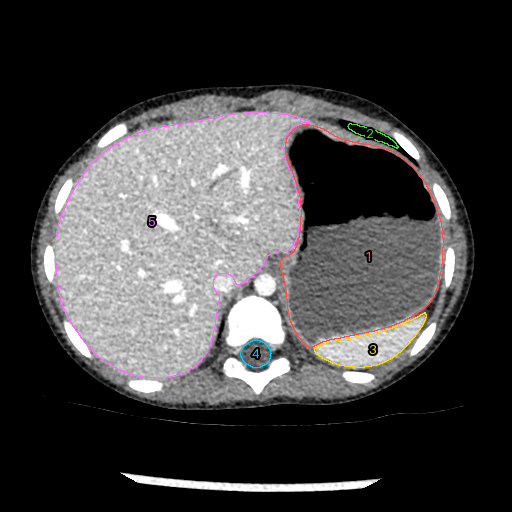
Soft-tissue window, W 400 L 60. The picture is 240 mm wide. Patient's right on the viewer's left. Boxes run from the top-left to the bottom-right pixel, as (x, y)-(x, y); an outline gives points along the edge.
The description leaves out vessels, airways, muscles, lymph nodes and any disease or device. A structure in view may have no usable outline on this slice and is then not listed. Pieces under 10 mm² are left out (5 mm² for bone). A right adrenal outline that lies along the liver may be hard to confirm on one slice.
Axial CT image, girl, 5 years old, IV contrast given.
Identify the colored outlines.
1: stomach
2: left lung
3: spleen
4: spinal canal
5: liver
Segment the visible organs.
- Liver: outline (244, 112) (288, 114) (309, 120) (293, 127) (282, 146) (299, 206) (298, 233) (294, 244) (286, 251) (268, 255) (263, 265) (240, 284) (236, 284) (227, 273) (216, 275) (213, 287) (219, 294) (219, 300) (213, 335) (205, 355) (189, 370) (154, 378) (133, 375) (109, 365) (83, 341) (60, 300) (55, 237) (70, 194) (87, 167) (100, 154) (128, 136) (151, 128)
- Spinal canal: (240, 340)-(271, 367)
- Stomach: outline (302, 124) (323, 128) (345, 140) (386, 148) (403, 157) (431, 193) (443, 238) (437, 288) (424, 308) (394, 325) (330, 339) (312, 347) (306, 346) (292, 327) (280, 269) (280, 260) (294, 250) (298, 241) (301, 215) (300, 197) (285, 154) (285, 142) (289, 133)
- Spleen: outline (424, 312) (426, 314) (425, 320) (415, 336) (400, 352) (382, 363) (364, 367) (344, 366) (332, 363) (314, 351) (316, 346) (325, 342) (382, 331)
- Left lung: outline (349, 123) (357, 124) (360, 126) (376, 130) (392, 139) (398, 147) (396, 148) (381, 141) (377, 141) (355, 133) (348, 128) (347, 126)
- Bones: (43, 245)-(55, 281); (55, 179)-(72, 213); (64, 322)-(90, 357); (98, 124)-(126, 147); (129, 379)-(162, 392); outline (229, 358) (234, 358) (240, 362) (248, 372) (263, 372) (269, 368) (274, 360) (280, 358) (284, 358) (287, 360) (289, 369) (280, 376) (272, 378) (259, 393) (256, 393) (251, 386) (242, 379) (237, 377) (230, 377) (226, 374) (224, 364) (226, 360); (226, 296)-(284, 346); (343, 371)-(373, 383); (394, 133)-(419, 159); (410, 323)-(435, 355); (433, 184)-(450, 218); (444, 248)-(454, 286)
- Skin surface: outline (270, 84) (328, 88) (363, 98) (391, 114) (435, 155) (459, 193) (473, 237) (473, 271) (463, 305) (443, 340) (424, 361) (394, 383) (352, 401) (329, 405) (182, 411) (124, 396) (75, 362) (59, 343) (44, 316) (34, 287) (30, 259) (32, 233) (42, 199) (66, 160) (104, 124) (131, 106) (182, 90)